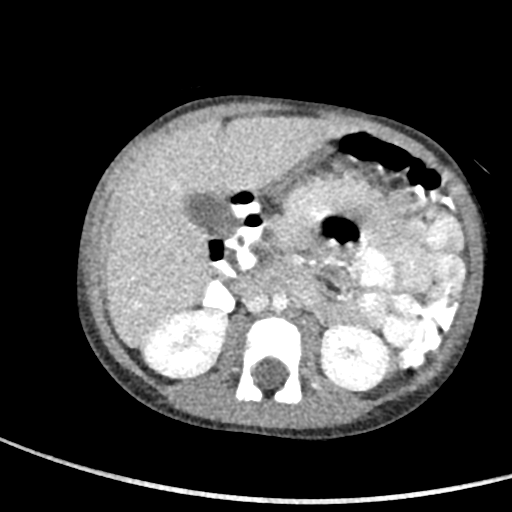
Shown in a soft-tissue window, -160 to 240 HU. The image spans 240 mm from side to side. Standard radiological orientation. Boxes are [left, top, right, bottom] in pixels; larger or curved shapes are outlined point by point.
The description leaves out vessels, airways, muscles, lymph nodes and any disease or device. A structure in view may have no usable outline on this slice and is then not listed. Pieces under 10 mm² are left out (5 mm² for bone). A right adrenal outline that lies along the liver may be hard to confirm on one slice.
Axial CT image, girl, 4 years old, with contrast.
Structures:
Liver at outline 254,117 313,118 351,127 323,139 290,170 264,183 232,191 186,191 181,197 181,212 185,222 205,239 209,281 196,305 156,322 145,332 138,348 128,347 112,326 100,279 102,225 116,186 130,164 163,138 206,122. Right kidney: outline 200,309 215,309 227,315 223,342 212,365 190,378 167,376 148,366 142,354 146,334 167,318. Gallbladder: [183, 191, 237, 237]. Large intestine at outline 243,189 252,189 256,193 265,216 265,223 252,248 257,259 256,263 226,282 226,288 236,298 233,311 228,313 202,304 214,272 207,241 229,238 239,231 239,219 228,195; outline 354,130 367,130 382,135 437,168 447,183 458,214 455,215 442,203 423,206 412,193 403,191 397,182 384,181 363,169 333,169 324,159 324,143 334,136; outline 450,280 459,302 447,333 434,352 421,366 409,370 401,369 396,363 396,356 412,341 422,308 434,302. The duodenum is at outline 270,265 286,265 296,269 323,294 326,301 325,305 316,312 310,312 302,308 284,290 272,292 254,290 244,294 236,294 230,290 229,284 236,277 255,267. The pancreas is at [262, 255, 293, 264]. Small intestine: outline 322,172 360,178 382,192 396,190 410,194 424,209 440,205 461,225 464,237 461,258 465,268 461,293 455,290 450,277 437,296 419,309 417,323 404,347 391,345 380,333 365,325 326,323 321,312 340,292 339,289 328,279 311,273 305,256 285,253 270,240 267,223 280,211 285,191 306,176. Left kidney at outline 336,325 363,327 380,337 393,356 392,372 376,385 360,391 344,388 328,378 321,368 320,348 324,332. The skeleton is at outline 271,318 284,319 294,325 299,333 300,355 297,378 301,398 296,403 280,402 275,399 276,393 284,387 290,371 280,359 271,355 264,356 250,367 253,384 260,391 261,398 257,401 236,397 243,373 244,354 248,348 247,334 255,323. Outer skin contour: outline 222,93 257,93 327,101 388,116 435,141 466,176 485,216 492,241 493,273 489,293 477,329 454,372 429,399 400,419 355,437 332,441 290,441 249,433 204,430 163,415 137,400 109,374 90,346 76,308 73,270 82,219 100,176 119,150 157,117 190,100.